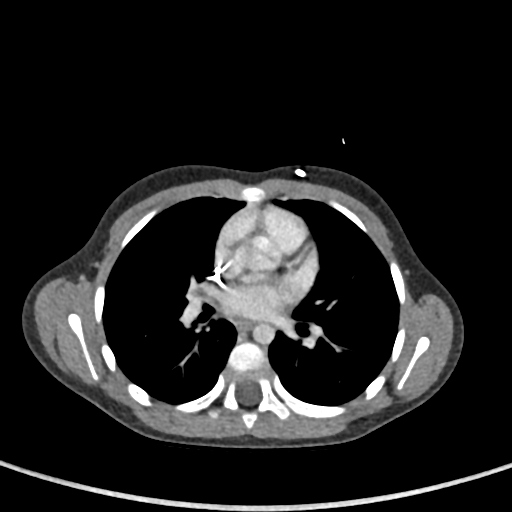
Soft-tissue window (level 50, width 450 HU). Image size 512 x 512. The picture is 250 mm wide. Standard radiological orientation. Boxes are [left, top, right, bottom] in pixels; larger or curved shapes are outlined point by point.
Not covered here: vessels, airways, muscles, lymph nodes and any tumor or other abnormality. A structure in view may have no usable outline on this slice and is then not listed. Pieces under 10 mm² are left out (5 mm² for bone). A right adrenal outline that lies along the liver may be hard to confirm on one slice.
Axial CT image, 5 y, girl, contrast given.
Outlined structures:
| Structure | Location |
|---|---|
| Right lung | outline 194,198 224,198 242,205 223,221 217,232 210,273 201,279 189,274 189,283 183,294 186,303 177,320 196,337 191,349 169,371 180,368 181,380 184,380 184,365 192,354 200,356 199,334 209,332 212,322 228,322 235,330 235,342 208,391 188,401 171,403 151,395 118,364 106,336 104,301 112,269 131,240 159,214 |
| Heart | outline 256,205 273,206 298,217 312,238 317,257 317,272 311,286 287,314 277,318 253,319 234,314 223,303 216,280 215,250 224,225 240,210 |
| Esophagus | [234, 320, 253, 331] |
| Spinal canal | outline 246,377 252,378 256,381 262,393 260,400 255,404 249,406 241,404 235,397 236,387 |
| Left lung | outline 290,200 321,202 351,221 383,257 397,296 397,331 387,360 361,392 335,405 310,403 294,396 282,384 268,355 270,345 279,332 309,350 320,338 336,352 344,349 331,341 315,321 297,319 293,315 316,283 321,265 318,244 307,222 284,205 |
| Bones | outline 72,314 78,316 80,320 83,341 89,355 89,360 93,368 95,377 86,361 81,341 68,322 68,318; [94, 288, 103, 318]; [102, 346, 114, 369]; outline 148,214 151,214 151,216 147,222 125,243 124,239 128,232 142,218; [128, 385, 148, 404]; outline 220,378 222,378 223,380 223,387 219,394 206,406 194,411 183,411 180,409 180,406 183,404 196,400 207,394 216,385; [225, 386, 236, 409]; outline 243,344 254,345 261,353 262,359 254,367 239,370 236,369 230,363 230,356 237,347; [243, 188, 262, 201]; [244, 414, 255, 426]; outline 276,379 282,387 297,400 317,406 336,407 340,408 341,411 338,414 329,417 312,417 290,409 287,416 282,418 271,410 261,410 260,404 263,398 261,381 266,380 272,384; outline 335,204 338,204 346,208 354,214 362,224 360,226 354,222 339,210 334,205; [366, 377, 383, 397]; [391, 265, 404, 300]; [392, 332, 403, 359]; outline 422,337 425,337 428,340 429,344 427,348 416,359 403,383 400,386 400,382 407,371 414,354 416,345 |
| Skin surface | outline 184,165 238,170 265,170 289,165 320,166 345,172 372,188 391,209 418,257 447,290 459,310 463,326 461,351 443,385 417,407 357,439 316,449 258,452 197,448 151,439 124,426 56,379 39,362 26,341 22,313 30,290 44,274 84,244 108,207 124,190 154,172 |